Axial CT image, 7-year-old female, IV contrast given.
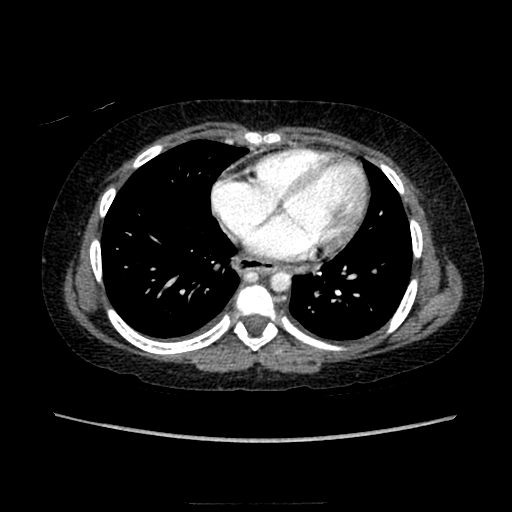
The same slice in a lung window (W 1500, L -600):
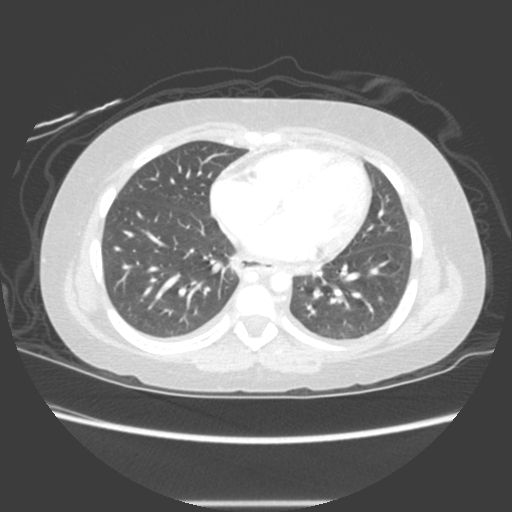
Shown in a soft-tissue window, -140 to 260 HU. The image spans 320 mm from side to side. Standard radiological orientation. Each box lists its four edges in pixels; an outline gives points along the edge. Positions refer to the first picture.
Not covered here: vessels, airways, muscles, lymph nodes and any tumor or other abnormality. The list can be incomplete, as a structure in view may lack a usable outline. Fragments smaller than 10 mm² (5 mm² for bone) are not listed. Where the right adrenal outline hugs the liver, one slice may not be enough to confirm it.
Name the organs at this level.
Right lung, heart, esophagus, vertebral canal and left lung.
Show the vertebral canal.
Outline (256, 316) (264, 319) (265, 326) (260, 333) (252, 334) (248, 330) (245, 322) (247, 318).
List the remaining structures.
- Right lung: outline (192, 140) (210, 140) (246, 150) (222, 170) (209, 191) (211, 215) (235, 248) (228, 265) (239, 282) (223, 308) (200, 327) (183, 335) (155, 337) (127, 323) (108, 297) (102, 267) (104, 220) (116, 195) (136, 170) (160, 154) with a hole (173, 276) (177, 277) (176, 281) (163, 290) (165, 282)
- Heart: outline (281, 145) (310, 145) (338, 150) (355, 159) (365, 172) (370, 189) (365, 214) (350, 240) (329, 257) (293, 263) (246, 252) (228, 238) (216, 219) (211, 190) (219, 175) (248, 154)
- Esophagus: outline (240, 257) (251, 257) (274, 262) (277, 265) (276, 269) (256, 269) (243, 272) (238, 270) (236, 267) (236, 263)
- Left lung: outline (365, 162) (383, 173) (401, 201) (411, 238) (409, 278) (395, 310) (377, 329) (355, 339) (322, 337) (307, 329) (290, 312) (292, 279) (307, 274) (321, 276) (322, 266) (333, 259) (360, 228) (372, 194) with a hole (345, 265) (349, 273) (357, 274) (355, 279) (346, 280) (341, 274) with a hole (336, 288) (342, 292) (342, 298) (339, 302) (332, 302)
- Bone: outline (94, 241) (98, 242) (100, 250) (101, 274) (99, 280) (95, 276) (90, 261) (89, 251); left=100, top=189, right=115, bottom=215; outline (110, 311) (113, 311) (132, 330) (142, 337) (165, 343) (180, 342) (197, 337) (209, 331) (226, 315) (229, 318) (229, 324) (218, 338) (207, 345) (185, 352) (160, 354) (146, 351) (127, 340) (111, 322) (109, 317); outline (154, 146) (160, 146) (161, 148) (159, 152) (140, 165) (135, 166) (134, 162) (136, 159) (146, 150); outline (239, 322) (243, 325) (247, 333) (247, 336) (251, 339) (260, 338) (263, 335) (263, 332) (269, 323) (273, 324) (277, 331) (271, 339) (254, 350) (249, 345) (246, 344) (234, 331) (236, 325); outline (255, 285) (261, 286) (268, 293) (272, 302) (272, 309) (274, 311) (273, 319) (268, 315) (263, 315) (255, 312) (245, 314) (238, 307) (237, 299) (241, 291) (247, 287); left=245, top=133, right=262, bottom=143; left=264, top=134, right=279, bottom=142; outline (284, 317) (304, 335) (328, 346) (332, 346) (336, 349) (320, 348) (299, 339) (285, 328) (282, 322) (282, 318); left=381, top=165, right=403, bottom=192; outline (412, 281) (415, 281) (416, 283) (416, 293) (413, 302) (401, 323) (395, 329) (390, 331) (389, 329) (391, 321); outline (412, 221) (414, 221) (419, 226) (422, 234) (422, 248) (418, 256) (414, 253) (413, 250) (412, 235) (410, 230) (410, 225)
- Body surface (skin): outline (215, 98) (354, 104) (407, 124) (434, 147) (453, 173) (469, 208) (484, 272) (483, 296) (477, 315) (464, 337) (448, 353) (428, 365) (394, 377) (338, 389) (214, 392) (150, 385) (96, 367) (67, 345) (50, 318) (41, 284) (44, 233) (66, 177) (86, 149) (122, 120) (165, 104)